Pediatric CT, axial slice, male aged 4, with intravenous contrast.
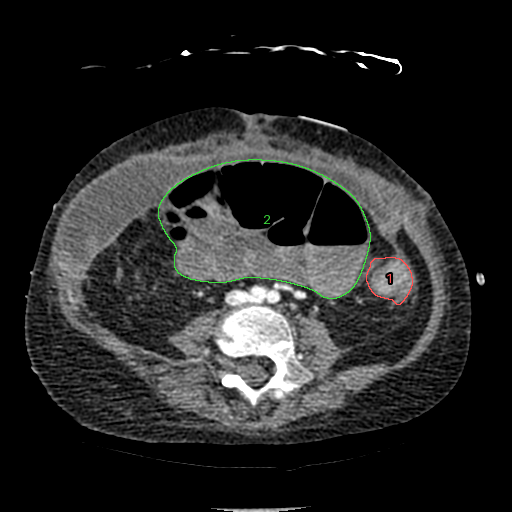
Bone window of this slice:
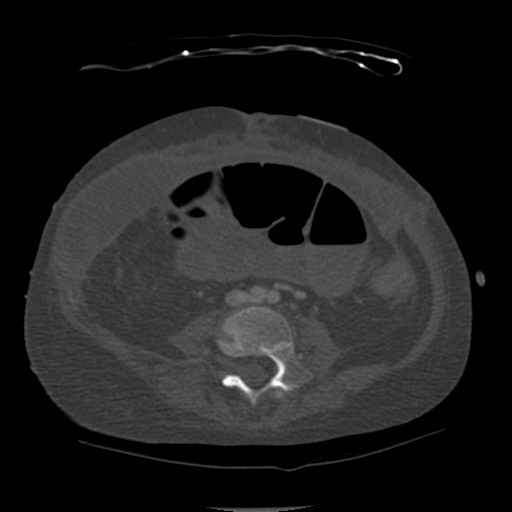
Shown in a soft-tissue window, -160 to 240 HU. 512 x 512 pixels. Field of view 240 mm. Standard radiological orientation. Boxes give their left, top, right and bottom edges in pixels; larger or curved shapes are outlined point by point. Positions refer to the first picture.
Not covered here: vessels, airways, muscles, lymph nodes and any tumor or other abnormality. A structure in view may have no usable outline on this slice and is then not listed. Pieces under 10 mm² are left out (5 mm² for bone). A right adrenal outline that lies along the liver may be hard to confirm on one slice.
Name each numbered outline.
1: large intestine
2: small intestine
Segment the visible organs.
Small intestine: outline (248, 159) (282, 161) (308, 168) (334, 181) (355, 198) (367, 221) (370, 241) (361, 273) (348, 292) (327, 298) (306, 287) (275, 279) (244, 277) (208, 282) (190, 279) (177, 272) (174, 267) (176, 248) (158, 218) (161, 200) (172, 187) (192, 174) (217, 164)
Large intestine: left=366, top=257, right=412, bottom=304
Bones: outline (252, 306) (266, 308) (285, 321) (291, 331) (293, 351) (311, 374) (311, 378) (297, 390) (283, 391) (278, 396) (277, 390) (271, 387) (257, 403) (238, 387) (224, 385) (222, 379) (227, 374) (239, 376) (252, 391) (257, 392) (275, 375) (275, 362) (267, 355) (259, 353) (229, 355) (218, 343) (220, 340) (228, 343) (232, 341) (224, 330) (225, 321) (235, 312)
Skin surface: outline (200, 108) (303, 116) (335, 124) (376, 146) (427, 192) (449, 228) (473, 282) (471, 329) (465, 364) (452, 389) (437, 404) (413, 419) (374, 431) (297, 444) (218, 445) (146, 443) (114, 437) (80, 424) (52, 399) (30, 361) (24, 321) (32, 268) (55, 204) (76, 174) (113, 142) (163, 118)